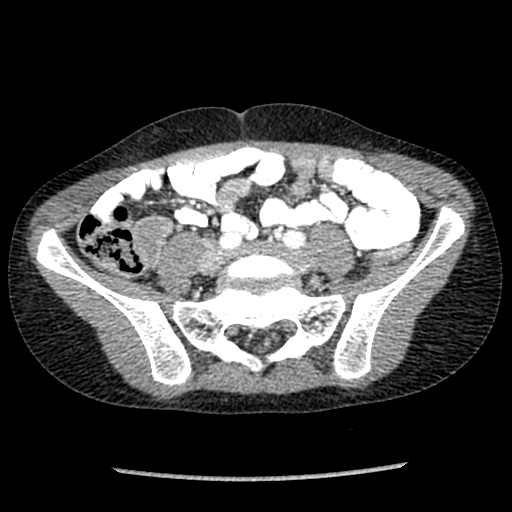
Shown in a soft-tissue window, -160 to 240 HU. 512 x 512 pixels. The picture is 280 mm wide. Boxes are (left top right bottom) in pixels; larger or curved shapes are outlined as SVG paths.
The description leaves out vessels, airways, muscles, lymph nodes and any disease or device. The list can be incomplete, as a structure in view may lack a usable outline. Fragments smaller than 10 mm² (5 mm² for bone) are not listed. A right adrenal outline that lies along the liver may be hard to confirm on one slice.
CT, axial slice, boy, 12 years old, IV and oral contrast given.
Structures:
Large intestine: outline M118 204H124L131 213L133 242L146 264V270L141 275L134 277L114 275L99 268L81 250L76 238V230L83 214H93L106 222Z; outline M407 242L412 243L413 249L408 255L398 261L384 265H373L367 258V255L369 253L389 250Z
Small intestine: outline M243 147L292 157L348 158L378 168L394 177L416 197L420 207L417 234L395 245L360 249L352 242L341 221H320L296 226L277 223L261 227L256 238L247 239L241 231L221 232L220 212L201 198L176 192L167 172L161 176L160 189L155 190L148 185L137 201L124 193L123 199L113 206L105 220L90 211L103 193L135 172L198 164Z; (133 216 173 268); (173 207 208 227)
Skeleton: outline M51 229L55 231L74 262L100 285L123 296L157 303L188 356L190 372L183 382L169 384L154 379L146 349L129 319L94 289L47 268L38 261L36 256L42 236Z; outline M286 285L309 297L339 294L344 310L325 341L310 346L300 356L281 360L271 361L268 357L296 334L298 327L293 321L284 318L263 327L230 324L223 335L260 362L261 367L257 370L239 361H225L211 351L200 349L186 338L173 318V307L177 301L203 302L218 296L226 288L260 296Z; (227 254 289 278); outline M443 207L450 208L459 215L464 225L463 233L412 277L387 305L373 335L369 370L358 377L347 379L340 376L335 370L334 355L352 314L355 299L359 294L387 286L409 268L434 231Z
Outer skin contour: outline M270 103H299L331 110L377 131L443 154L474 178L489 207L501 258L499 306L479 349L453 374L421 391L386 401L307 413L206 414L129 408L82 395L53 377L24 342L14 319L8 292L12 233L29 198L58 174L170 114L207 106L244 109Z